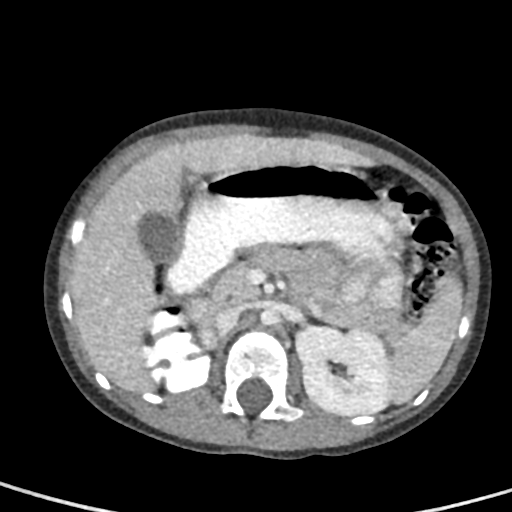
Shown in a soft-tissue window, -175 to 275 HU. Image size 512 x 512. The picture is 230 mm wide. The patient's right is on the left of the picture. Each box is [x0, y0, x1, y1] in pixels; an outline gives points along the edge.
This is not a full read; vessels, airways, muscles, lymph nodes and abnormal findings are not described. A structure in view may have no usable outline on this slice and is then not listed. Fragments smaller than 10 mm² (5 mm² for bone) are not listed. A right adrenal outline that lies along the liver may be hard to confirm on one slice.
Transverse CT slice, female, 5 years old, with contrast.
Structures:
The liver is at outline 228,136 318,140 364,156 373,163 257,163 204,175 184,166 181,169 179,211 175,213 160,204 146,205 137,213 132,226 135,249 153,267 153,285 140,351 145,370 157,391 140,392 121,387 111,381 92,359 75,318 74,271 89,222 108,188 151,153 177,143. The gallbladder is at [134, 206, 183, 265]. The spleen is at outline 446,276 457,276 461,281 462,305 454,337 443,361 430,380 409,400 395,403 390,398 395,349 420,321 438,291 440,280. Stomach at outline 284,164 342,168 378,186 389,199 401,224 399,253 388,259 363,259 318,241 238,245 233,259 206,279 199,294 182,297 171,293 164,280 184,250 181,213 189,190 207,178 232,170. Pancreas: [207, 260, 261, 306]; [384, 322, 411, 344]. Duodenum: [184, 295, 218, 351]. The small intestine is at outline 305,243 326,244 357,260 394,260 403,274 399,319 377,334 368,329 348,328 316,318 299,309 290,299 292,282 284,272 265,270 259,263 240,255 248,247. The large intestine is at outline 159,280 170,294 181,299 198,347 210,355 209,373 204,384 177,393 170,392 163,383 160,386 155,381 147,370 142,355 147,310 154,285; outline 398,180 424,190 440,208 455,235 463,267 461,275 447,274 438,280 433,297 413,324 402,316 405,272 400,255 404,230 386,192 386,185. Left kidney at outline 307,326 326,326 341,334 359,329 377,336 391,359 389,404 374,413 355,416 330,413 316,405 306,392 303,365 296,350 296,334. The bones are at [62, 293, 71, 318]; [71, 220, 84, 243]; [96, 373, 109, 389]; [143, 393, 161, 403]; outline 253,331 272,336 283,348 287,364 285,400 290,407 303,412 299,417 292,420 260,417 272,401 273,393 265,380 255,373 244,379 236,390 236,399 243,413 240,415 232,411 225,413 222,411 221,406 224,403 227,385 226,364 230,350 242,336; [351, 415, 373, 424]; [414, 390, 427, 404]; [459, 317, 468, 337]. The skin surface is at outline 240,107 273,107 330,116 370,128 400,142 429,161 452,182 482,230 490,258 491,293 487,324 477,357 454,394 430,417 395,439 345,455 301,459 191,451 148,437 104,414 79,390 58,355 45,314 44,267 54,226 74,188 107,151 148,124 194,111.